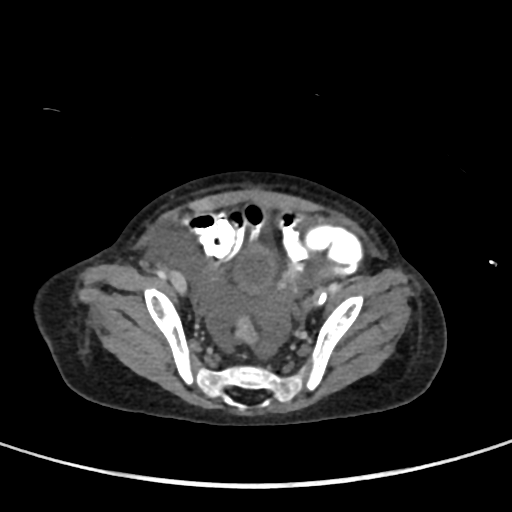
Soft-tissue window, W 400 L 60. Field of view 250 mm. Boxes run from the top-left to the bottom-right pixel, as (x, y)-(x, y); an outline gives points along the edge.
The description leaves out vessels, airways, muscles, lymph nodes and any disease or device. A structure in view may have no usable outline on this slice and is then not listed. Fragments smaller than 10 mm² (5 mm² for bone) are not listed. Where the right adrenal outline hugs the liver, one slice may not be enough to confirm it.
Axial CT, 2-year-old male, with contrast.
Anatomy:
[{"structure": "small intestine", "location": ["outline (251, 201) (261, 203) (266, 210) (259, 237) (244, 245) (230, 260) (223, 262) (217, 272) (212, 273) (208, 268) (199, 238) (180, 223) (183, 213) (185, 211) (219, 213) (235, 205) (243, 206)", "outline (284, 210) (292, 210) (317, 222) (351, 231) (362, 248) (362, 258) (357, 270) (342, 277) (324, 277) (321, 270) (330, 266) (331, 261) (313, 249) (309, 252) (307, 263) (301, 272) (297, 293) (276, 291) (274, 287) (287, 265) (282, 235) (275, 224) (278, 214)"]},
{"structure": "large intestine", "location": ["(234, 315)-(259, 344)"]},
{"structure": "urinary bladder", "location": ["(232, 245)-(276, 294)"]},
{"structure": "skeleton", "location": ["outline (152, 288) (161, 292) (171, 302) (181, 323) (188, 349) (189, 370) (192, 377) (190, 383) (187, 383) (180, 375) (169, 342) (148, 311) (144, 293) (147, 289)", "outline (243, 367) (256, 368) (283, 379) (297, 376) (300, 380) (300, 387) (288, 401) (280, 401) (275, 397) (274, 392) (267, 387) (245, 387) (231, 383) (223, 383) (219, 387) (220, 389) (234, 403) (243, 406) (240, 407) (228, 403) (219, 396) (211, 395) (205, 391) (197, 381) (197, 376) (202, 369) (211, 373) (217, 373) (228, 369)", "outline (358, 296) (362, 298) (358, 314) (333, 347) (321, 379) (314, 388) (310, 389) (307, 386) (307, 383) (314, 364) (313, 352) (322, 326) (341, 303) (350, 297)"]},
{"structure": "outer skin contour", "location": ["outline (234, 170) (280, 172) (312, 180) (358, 202) (387, 229) (403, 255) (431, 287) (445, 321) (446, 345) (441, 366) (420, 395) (386, 411) (343, 419) (296, 425) (226, 427) (106, 407) (79, 395) (62, 378) (32, 312) (34, 297) (41, 285) (67, 266) (107, 246) (149, 202) (161, 194) (196, 178)"]}]